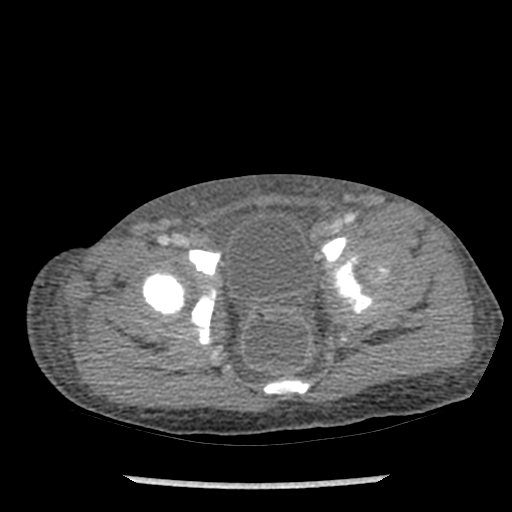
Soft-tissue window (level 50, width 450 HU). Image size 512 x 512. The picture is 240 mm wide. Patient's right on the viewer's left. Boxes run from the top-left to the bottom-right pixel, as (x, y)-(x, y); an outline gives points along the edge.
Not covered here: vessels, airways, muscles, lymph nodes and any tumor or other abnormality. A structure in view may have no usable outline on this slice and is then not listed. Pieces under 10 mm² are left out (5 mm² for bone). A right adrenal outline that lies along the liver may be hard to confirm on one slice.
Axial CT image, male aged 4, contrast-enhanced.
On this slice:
Right femoral head: (142, 271)-(185, 314)
Urinary bladder: outline (265, 213) (284, 214) (297, 222) (311, 256) (315, 277) (307, 289) (293, 296) (241, 300) (232, 294) (227, 280) (230, 241) (243, 222)
Rectum: outline (273, 301) (300, 304) (313, 331) (309, 360) (299, 370) (285, 375) (257, 371) (242, 354) (242, 333) (248, 312) (258, 303)
Left femoral head: (364, 260)-(392, 286)
Other bones: (189, 249)-(219, 275); outline (212, 290) (215, 291) (215, 296) (213, 300) (213, 309) (209, 321) (209, 341) (203, 344) (199, 340) (200, 336) (197, 329) (199, 326) (192, 321) (192, 311) (200, 299) (203, 296) (208, 296); (264, 380)-(308, 393); (322, 237)-(346, 261); outline (352, 258) (355, 258) (355, 261) (351, 263) (351, 271) (353, 278) (360, 286) (360, 292) (371, 299) (371, 303) (358, 313) (353, 308) (354, 303) (350, 302) (348, 297) (344, 297) (341, 295) (339, 289) (335, 284) (336, 270)
Skin surface: outline (268, 173) (331, 177) (386, 190) (425, 208) (458, 237) (485, 278) (500, 311) (495, 344) (471, 391) (455, 403) (424, 413) (373, 419) (341, 427) (250, 437) (166, 435) (110, 421) (63, 396) (40, 370) (28, 341) (27, 300) (41, 268) (56, 255) (93, 242) (130, 212) (164, 194) (210, 180)